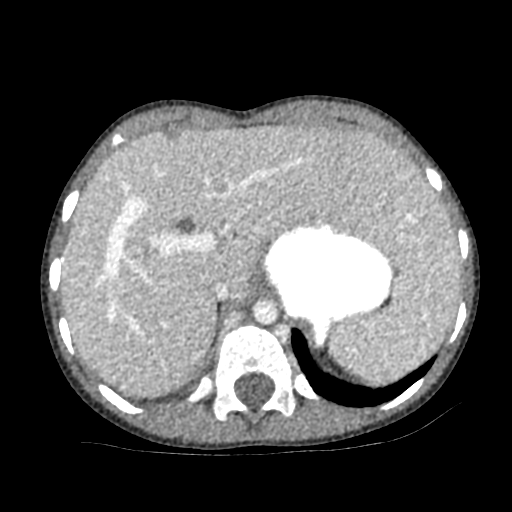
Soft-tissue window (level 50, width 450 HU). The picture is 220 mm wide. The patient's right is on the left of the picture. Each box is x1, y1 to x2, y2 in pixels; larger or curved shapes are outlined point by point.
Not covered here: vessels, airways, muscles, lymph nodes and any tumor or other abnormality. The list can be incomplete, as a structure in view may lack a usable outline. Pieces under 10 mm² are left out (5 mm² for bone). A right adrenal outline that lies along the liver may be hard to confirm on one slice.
Transverse CT slice, 7-year-old boy, IV contrast given.
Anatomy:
- Liver: outline [286, 124, 359, 128, 381, 136, 400, 150, 428, 181, 451, 220, 460, 253, 461, 299, 424, 287, 398, 273, 378, 244, 342, 229, 328, 219, 293, 225, 278, 231, 264, 245, 246, 295, 218, 305, 211, 346, 192, 379, 181, 388, 156, 397, 137, 397, 117, 389, 104, 380, 80, 352, 61, 295, 62, 261, 68, 232, 91, 176, 116, 151, 159, 130]
- Spinal canal: x1=237 y1=374 x2=271 y2=404
- Stomach: outline [320, 222, 328, 222, 340, 231, 376, 246, 391, 264, 392, 284, 380, 306, 334, 326, 322, 347, 315, 350, 311, 325, 285, 312, 263, 271, 262, 261, 268, 246, 277, 236, 292, 228]
- Left lung: outline [294, 330, 298, 331, 303, 337, 307, 351, 320, 371, 353, 386, 361, 386, 373, 391, 385, 388, 397, 383, 427, 362, 430, 361, 430, 365, 418, 379, 390, 399, 375, 405, 344, 405, 328, 399, 314, 390, 292, 347, 292, 332]
- Spleen: outline [397, 277, 436, 294, 455, 298, 457, 311, 448, 332, 428, 357, 389, 383, 370, 385, 331, 355, 329, 337, 336, 327, 381, 311, 391, 297]
- Skeleton: x1=49 y1=258 x2=62 y2=290; x1=59 y1=318 x2=73 y2=353; x1=62 y1=190 x2=78 y2=221; x1=99 y1=384 x2=141 y2=413; x1=113 y1=135 x2=121 y2=143; x1=189 y1=377 x2=211 y2=401; outline [248, 325, 264, 329, 275, 336, 291, 370, 291, 385, 294, 385, 296, 376, 302, 374, 316, 399, 302, 395, 293, 387, 291, 394, 295, 405, 290, 415, 287, 416, 277, 409, 265, 410, 262, 407, 275, 391, 275, 383, 262, 371, 247, 371, 233, 383, 236, 397, 246, 408, 228, 411, 223, 420, 216, 417, 215, 381, 223, 339, 233, 330]; outline [421, 379, 423, 380, 421, 385, 407, 399, 393, 407, 387, 409, 382, 408, 383, 406, 394, 400]; x1=426 y1=168 x2=442 y2=190; x1=450 y1=302 x2=466 y2=341; x1=458 y1=229 x2=468 y2=258
- Outer skin contour: outline [304, 95, 348, 98, 388, 114, 422, 145, 452, 185, 469, 220, 479, 264, 475, 316, 457, 360, 439, 387, 417, 408, 387, 425, 342, 441, 299, 447, 203, 450, 161, 445, 123, 430, 96, 412, 74, 390, 56, 359, 46, 330, 40, 289, 42, 257, 50, 222, 65, 185, 99, 136, 117, 119, 137, 107, 162, 100, 190, 100, 241, 109]